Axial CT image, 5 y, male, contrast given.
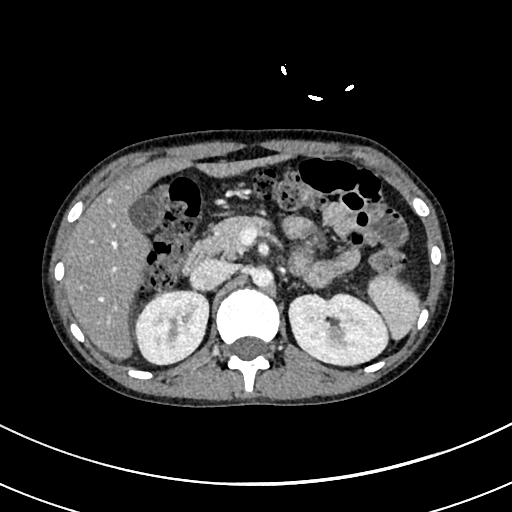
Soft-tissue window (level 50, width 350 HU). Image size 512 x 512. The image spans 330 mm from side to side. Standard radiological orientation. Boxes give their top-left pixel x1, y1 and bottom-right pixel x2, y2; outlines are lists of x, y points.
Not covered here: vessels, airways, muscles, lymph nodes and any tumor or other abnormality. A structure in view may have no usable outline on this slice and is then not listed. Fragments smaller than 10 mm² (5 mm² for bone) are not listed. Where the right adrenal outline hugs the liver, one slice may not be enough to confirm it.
Structures:
Liver: outline [279, 154, 292, 155, 224, 176, 211, 175, 195, 165, 171, 171, 126, 204, 123, 214, 127, 224, 147, 240, 141, 278, 127, 313, 131, 353, 125, 358, 117, 358, 94, 343, 72, 310, 65, 269, 72, 234, 92, 202, 124, 177, 158, 162, 227, 163]; 48.1 cm². Gallbladder: x1=125 y1=195 x2=160 y2=231; 4.3 cm². The right kidney is at outline [173, 291, 190, 291, 202, 295, 208, 304, 207, 322, 203, 335, 193, 351, 177, 361, 157, 364, 142, 354, 136, 337, 136, 323, 150, 301]; 17.5 cm². Large intestine at outline [175, 176, 188, 176, 198, 183, 201, 191, 199, 222, 191, 237, 191, 246, 178, 272, 175, 285, 161, 292, 140, 290, 148, 254, 155, 236, 160, 231, 162, 216, 160, 202, 151, 190, 169, 182]; x1=252 y1=168 x2=327 y2=211; x1=369 y1=247 x2=407 y2=275; 30.4 cm². Duodenum: outline [198, 242, 201, 242, 205, 245, 206, 253, 193, 267, 191, 272, 188, 275, 186, 275, 182, 272, 182, 269, 194, 245]; 1.7 cm². Pancreas: outline [238, 216, 258, 217, 270, 222, 271, 227, 268, 230, 264, 230, 253, 225, 247, 225, 239, 232, 238, 236, 239, 241, 245, 247, 244, 249, 235, 251, 222, 250, 211, 253, 204, 240, 209, 238, 213, 234, 212, 230, 214, 226, 227, 218]; 5.5 cm². The spinal canal is at x1=233 y1=337 x2=263 y2=359. The small intestine is at outline [312, 157, 344, 159, 372, 170, 382, 181, 384, 200, 401, 215, 408, 228, 408, 236, 401, 245, 380, 242, 361, 245, 358, 264, 337, 275, 329, 285, 317, 289, 288, 270, 288, 258, 301, 240, 288, 238, 281, 223, 285, 216, 298, 214, 322, 229, 327, 247, 315, 254, 314, 261, 332, 260, 348, 249, 334, 229, 322, 222, 324, 208, 337, 201, 340, 195, 327, 195, 310, 187, 298, 172, 298, 162]; 37.9 cm². Left kidney: outline [340, 293, 353, 296, 372, 307, 387, 328, 385, 346, 365, 362, 339, 365, 320, 360, 299, 345, 292, 331, 289, 307, 295, 298, 314, 294, 329, 300]; 23.3 cm². Spleen: x1=367 y1=276 x2=419 y2=339; 9.0 cm². Bones at x1=54 y1=262 x2=64 y2=279; x1=68 y1=202 x2=81 y2=221; x1=70 y1=324 x2=84 y2=341; x1=129 y1=370 x2=151 y2=379; outline [238, 290, 259, 292, 274, 303, 279, 322, 275, 334, 269, 341, 254, 335, 241, 336, 231, 343, 226, 343, 223, 340, 216, 320, 218, 310, 222, 302]; outline [233, 355, 244, 361, 251, 361, 258, 356, 261, 356, 268, 362, 268, 367, 265, 369, 258, 368, 256, 370, 251, 391, 247, 391, 245, 388, 242, 372, 237, 368, 232, 369, 228, 366, 228, 362]; x1=365 y1=362 x2=383 y2=372; x1=413 y1=198 x2=429 y2=215; x1=417 y1=310 x2=427 y2=328; x1=431 y1=246 x2=440 y2=264. Skin surface: outline [266, 128, 332, 130, 369, 138, 393, 153, 431, 191, 445, 214, 454, 259, 451, 302, 439, 333, 426, 351, 391, 382, 363, 395, 330, 403, 182, 407, 135, 399, 105, 386, 65, 348, 52, 325, 44, 300, 44, 246, 63, 201, 93, 167, 136, 142, 202, 130].